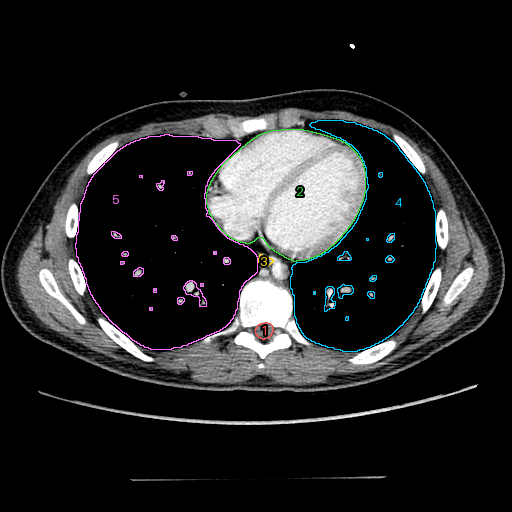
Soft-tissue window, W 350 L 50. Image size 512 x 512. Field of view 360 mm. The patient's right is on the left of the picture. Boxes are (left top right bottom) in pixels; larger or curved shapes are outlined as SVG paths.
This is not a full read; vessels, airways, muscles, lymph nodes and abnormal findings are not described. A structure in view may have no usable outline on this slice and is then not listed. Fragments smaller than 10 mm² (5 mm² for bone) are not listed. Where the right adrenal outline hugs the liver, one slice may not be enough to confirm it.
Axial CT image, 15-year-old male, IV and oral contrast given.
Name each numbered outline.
1: spinal canal
2: heart
3: esophagus
4: left lung
5: right lung
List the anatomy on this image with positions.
Spinal canal: (255 322 273 339)
Right lung: outline M164 134L236 140L240 143L207 182L204 194L206 215L228 238L256 254L257 272L241 287L237 309L225 327L181 347L150 349L132 340L101 311L86 284L75 243L80 203L93 174L126 144Z with a hole M139 267L143 272L134 276L133 272Z with a hole M190 280L200 290L205 306L199 305L198 296L185 292L183 287Z
Left lung: outline M317 120L355 122L384 134L419 173L435 210V261L417 306L391 335L357 351H342L311 341L303 335L294 316V296L290 288L292 265L320 256L340 241L356 221L368 187L366 168L358 152L339 137L309 125Z with a hole M345 251L351 258L338 260L337 258Z with a hole M343 284L350 285L353 291L340 298L337 289Z with a hole M328 286L334 289L330 299L335 304L325 311V289Z
Heart: outline M281 129H303L339 139L357 153L365 171L363 200L350 226L327 250L304 260L293 261L284 257L261 237L250 243L232 239L214 222L206 204L208 186L221 165L257 135Z
Esophagus: (258 254 273 267)
Bones: outline M44 269L49 271L52 275L58 290L68 303L83 318V323H80L70 310L59 299L50 295L46 291L39 277L40 272Z; (65 205 77 236); outline M70 260H73L77 264L83 276L85 286L81 293H79L75 288L69 273L68 265Z; outline M113 143H115L116 146L110 155L95 170L89 172L87 170L88 165L95 155L105 147Z; outline M101 319L110 324L124 335L145 356L151 359H142L115 342L103 330L99 322Z; outline M258 280L269 282L289 294L291 298V312L287 320L289 322L293 321L296 330L305 343L298 341L285 326H274L266 321L250 326L242 325L232 333H223L231 326L236 318L240 317L241 294L244 288L249 283Z; outline M241 332H247L251 334L258 343L263 345H267L273 341L276 336L284 333L287 334L290 340V344L286 348L274 350L262 358L257 352L251 348L237 344L234 341Z; (243 120 265 131); outline M389 341L393 342V348L378 360L365 364H356L351 361L353 358L362 352Z; outline M395 136L401 138L418 155L424 166V170L422 172L410 160L397 142Z; outline M437 270H439L440 273L439 285L432 302L428 308L424 310L422 299L433 273Z; (436 211 448 247); outline M468 268L472 270L469 280L453 299L449 303H446L444 298L448 291L455 280Z
Skin surface: outline M320 88L366 94L404 112L438 142L469 185L497 236L505 270L499 300L478 328L416 367L364 387L311 394L287 391L201 393L157 387L112 375L40 341L18 322L1 293V253L45 178L87 132L128 110L175 98L241 100Z